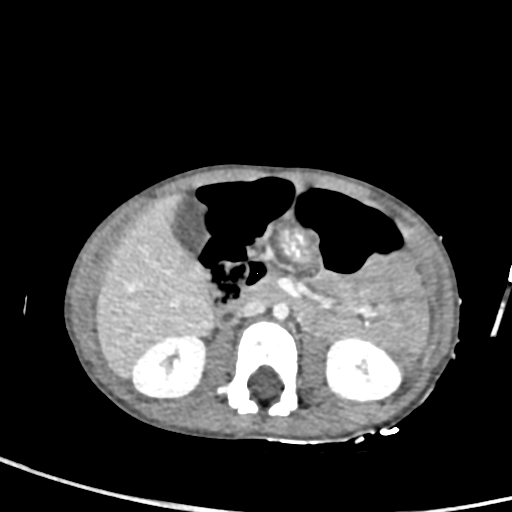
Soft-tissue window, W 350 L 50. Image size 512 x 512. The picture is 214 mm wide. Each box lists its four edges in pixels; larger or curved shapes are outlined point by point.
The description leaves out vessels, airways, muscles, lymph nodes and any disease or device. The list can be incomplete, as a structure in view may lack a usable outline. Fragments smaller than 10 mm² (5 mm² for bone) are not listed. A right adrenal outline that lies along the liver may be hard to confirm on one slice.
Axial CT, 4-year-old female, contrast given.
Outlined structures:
- Liver: outline (176, 193) (179, 197) (171, 212) (169, 230) (176, 245) (195, 261) (203, 276) (211, 299) (212, 328) (202, 336) (176, 333) (159, 339) (134, 360) (129, 377) (121, 378) (111, 371) (100, 349) (95, 317) (97, 295) (112, 257) (127, 231) (149, 206)
- Right kidney: outline (173, 336) (192, 336) (203, 343) (205, 365) (199, 382) (190, 392) (179, 397) (160, 398) (146, 395) (134, 385) (132, 369) (148, 349)
- Gallbladder: left=172, top=194, right=204, bottom=255
- Large intestine: outline (262, 175) (334, 188) (372, 204) (396, 220) (407, 245) (394, 255) (374, 259) (358, 273) (339, 275) (321, 267) (312, 235) (292, 219) (283, 217) (275, 223) (263, 245) (269, 273) (239, 298) (214, 310) (210, 286) (195, 257) (206, 243) (206, 231) (200, 205) (192, 191) (208, 182); left=395, top=354, right=420, bottom=384
- Duodenum: outline (248, 292) (286, 294) (307, 300) (321, 310) (343, 316) (345, 318) (343, 330) (334, 341) (320, 339) (302, 328) (296, 315) (286, 303) (279, 301) (268, 306) (258, 300) (250, 300) (244, 303) (240, 309) (239, 321) (225, 329) (220, 329) (216, 323) (217, 312) (237, 302)
- Spinal canal: left=249, top=369, right=282, bottom=399
- Pancreas: left=254, top=281, right=281, bottom=292
- Stomach: left=277, top=227, right=311, bottom=263
- Small intestine: outline (408, 248) (417, 265) (429, 305) (429, 332) (423, 352) (390, 355) (369, 339) (341, 337) (347, 318) (332, 310) (338, 300) (308, 286) (303, 279) (315, 275) (318, 269) (337, 276) (354, 276) (371, 262) (392, 257)
- Left kidney: outline (345, 338) (365, 340) (382, 350) (394, 362) (401, 374) (401, 383) (392, 394) (374, 401) (352, 402) (339, 398) (330, 390) (325, 378) (327, 353) (335, 342)
- Bones: outline (264, 321) (283, 328) (293, 338) (296, 348) (296, 407) (284, 416) (269, 413) (270, 408) (280, 401) (285, 385) (280, 375) (268, 364) (259, 365) (246, 382) (248, 398) (257, 406) (255, 412) (239, 413) (237, 408) (229, 404) (228, 394) (225, 391) (218, 391) (219, 388) (226, 387) (235, 376) (238, 347) (244, 331) (251, 325)
- Skin surface: outline (222, 166) (270, 172) (307, 168) (357, 180) (410, 207) (438, 235) (451, 260) (459, 291) (458, 338) (438, 382) (404, 420) (390, 428) (349, 439) (281, 440) (246, 435) (228, 440) (199, 438) (138, 421) (116, 406) (89, 378) (72, 346) (64, 319) (66, 283) (82, 245) (110, 212) (144, 188) (183, 172)